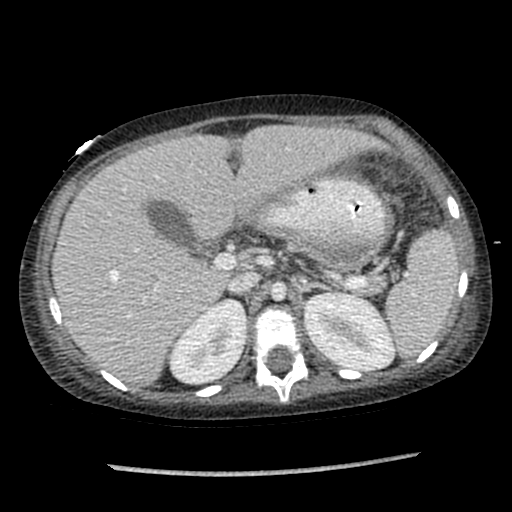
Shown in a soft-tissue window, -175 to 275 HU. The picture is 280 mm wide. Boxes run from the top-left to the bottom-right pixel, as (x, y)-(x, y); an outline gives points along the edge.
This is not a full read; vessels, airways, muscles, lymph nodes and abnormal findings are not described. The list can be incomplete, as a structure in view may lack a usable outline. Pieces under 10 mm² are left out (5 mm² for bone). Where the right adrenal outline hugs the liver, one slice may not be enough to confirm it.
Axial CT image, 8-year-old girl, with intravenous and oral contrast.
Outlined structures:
Spinal canal at (266, 347)-(292, 372). Liver: outline (264, 125) (356, 130) (379, 137) (391, 150) (362, 151) (311, 173) (268, 196) (249, 216) (208, 239) (200, 236) (187, 213) (174, 200) (166, 197) (147, 200) (142, 206) (143, 217) (157, 237) (232, 274) (221, 295) (173, 340) (154, 383) (136, 387) (112, 375) (72, 339) (52, 280) (52, 256) (71, 203) (95, 175) (137, 150) (199, 134) (235, 141); 113.1 cm². Gallbladder: outline (159, 199) (170, 200) (179, 208) (194, 234) (201, 242) (217, 242) (219, 246) (217, 253) (212, 257) (193, 253) (173, 244) (160, 235) (148, 222) (145, 214) (146, 206) (152, 201); 6.0 cm². The spleen is at outline (434, 229) (448, 231) (455, 241) (455, 292) (447, 313) (428, 344) (415, 356) (405, 358) (400, 355) (388, 323) (386, 298) (407, 276) (407, 255) (411, 244); 18.6 cm². The stomach is at outline (326, 174) (350, 175) (367, 182) (380, 194) (393, 218) (391, 231) (380, 249) (365, 264) (350, 272) (325, 267) (291, 243) (259, 230) (251, 218) (280, 194); 27.7 cm². Pancreas: (362, 274)-(387, 295); 1.3 cm². Left adrenal gland: outline (294, 273) (303, 274) (311, 280) (323, 283) (329, 286) (331, 290) (329, 291) (315, 288) (306, 292) (300, 292) (292, 284) (291, 276); 1.4 cm². Right kidney at outline (226, 298) (238, 301) (245, 312) (246, 336) (241, 356) (232, 369) (219, 379) (198, 384) (180, 381) (173, 376) (169, 367) (170, 355) (176, 341) (192, 322); 14.1 cm². Left kidney at outline (325, 293) (352, 295) (366, 300) (375, 308) (387, 326) (395, 350) (395, 355) (387, 366) (374, 371) (359, 370) (335, 363) (319, 351) (306, 329) (304, 307) (307, 300); 16.1 cm². Bones: (50, 298)-(61, 323); (101, 370)-(126, 390); (197, 385)-(220, 396); outline (269, 309) (283, 311) (292, 318) (291, 322) (296, 334) (295, 343) (298, 348) (292, 350) (287, 345) (278, 343) (269, 348) (266, 355) (260, 357) (262, 360) (265, 360) (263, 364) (271, 375) (282, 380) (292, 370) (295, 361) (294, 356) (299, 354) (302, 356) (307, 369) (307, 374) (291, 385) (285, 401) (280, 399) (273, 386) (259, 385) (256, 378) (259, 357) (256, 349) (258, 347) (257, 319); (340, 368)-(359, 379); (417, 342)-(437, 362); (447, 197)-(459, 217); (458, 272)-(467, 296). Skin surface: outline (290, 93) (353, 98) (384, 108) (424, 138) (460, 179) (479, 214) (491, 272) (491, 316) (485, 337) (473, 358) (451, 377) (404, 397) (351, 409) (264, 419) (184, 421) (153, 417) (88, 403) (60, 387) (44, 370) (30, 347) (20, 314) (18, 284) (22, 254) (32, 223) (76, 152) (92, 138) (155, 112) (242, 96).